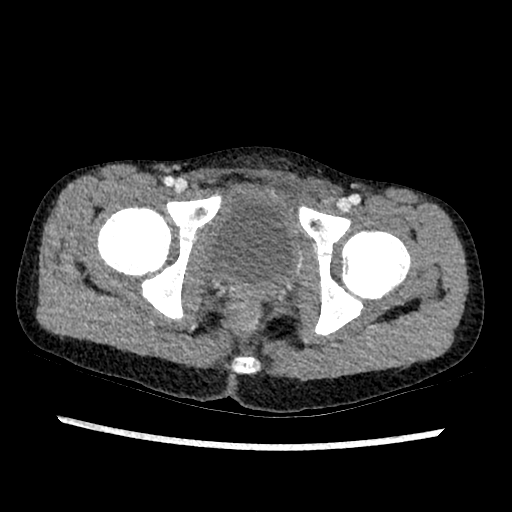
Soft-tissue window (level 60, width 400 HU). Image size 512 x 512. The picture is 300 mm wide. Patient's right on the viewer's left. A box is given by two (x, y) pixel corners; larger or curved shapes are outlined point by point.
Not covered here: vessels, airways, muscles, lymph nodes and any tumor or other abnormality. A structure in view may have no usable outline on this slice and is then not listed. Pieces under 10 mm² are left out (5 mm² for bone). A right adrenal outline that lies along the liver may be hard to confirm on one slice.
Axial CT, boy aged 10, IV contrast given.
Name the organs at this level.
Right proximal femur, urinary bladder, rectum and left femoral head.
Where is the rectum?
At (226, 296)-(261, 336).
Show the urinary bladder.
Outline (243, 185) (277, 193) (293, 215) (301, 264) (296, 276) (280, 285) (266, 289) (243, 288) (217, 278) (206, 267) (205, 250) (210, 231) (230, 191).
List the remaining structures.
Right proximal femur: outline (132, 208) (148, 209) (157, 213) (163, 219) (170, 234) (163, 262) (155, 269) (139, 274) (127, 273) (112, 267) (103, 258) (98, 246) (100, 231) (111, 216)
Left femoral head: outline (370, 231) (394, 236) (404, 246) (409, 257) (409, 267) (402, 281) (389, 292) (378, 297) (356, 294) (348, 287) (342, 276) (342, 255) (345, 245) (357, 234)
Other bones: outline (215, 195) (220, 197) (215, 215) (196, 229) (192, 240) (181, 287) (182, 316) (169, 318) (144, 297) (141, 286) (145, 280) (172, 265) (179, 256) (180, 228) (169, 214) (167, 204) (173, 201) (205, 199); (231, 357)-(259, 372); outline (302, 206) (350, 221) (344, 234) (332, 244) (330, 277) (347, 293) (359, 300) (362, 308) (359, 315) (327, 335) (318, 334) (315, 331) (321, 310) (319, 263) (316, 242) (299, 221) (299, 209)
Skin surface: outline (244, 146) (295, 152) (352, 176) (419, 190) (451, 207) (471, 235) (483, 285) (483, 320) (469, 352) (449, 369) (416, 385) (379, 397) (327, 409) (267, 413) (247, 409) (228, 400) (192, 401) (165, 395) (69, 363) (43, 351) (29, 339) (16, 308) (18, 269) (34, 214) (56, 182) (74, 170) (105, 162) (178, 160)